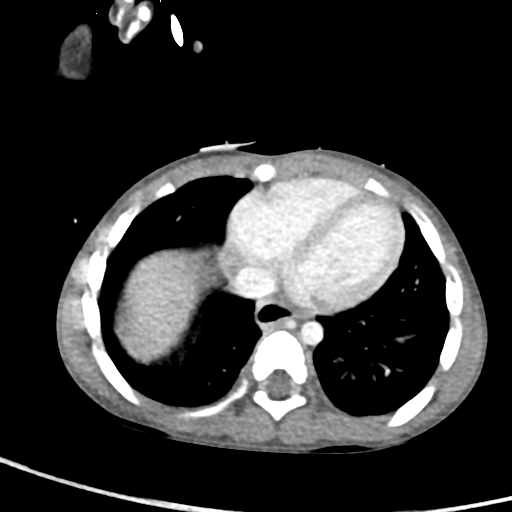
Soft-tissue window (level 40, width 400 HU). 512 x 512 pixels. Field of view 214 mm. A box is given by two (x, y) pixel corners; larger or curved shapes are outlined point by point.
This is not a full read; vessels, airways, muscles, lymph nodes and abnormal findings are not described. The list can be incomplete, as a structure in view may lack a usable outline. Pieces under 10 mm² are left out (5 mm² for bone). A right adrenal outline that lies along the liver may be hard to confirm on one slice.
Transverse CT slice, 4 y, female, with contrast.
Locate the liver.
Outline (199, 248) (214, 251) (223, 276) (222, 283) (203, 296) (185, 335) (172, 351) (153, 361) (139, 362) (124, 348) (114, 328) (116, 309) (131, 271) (140, 260) (151, 254).
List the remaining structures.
Spinal canal: (267, 370)-(292, 399)
Right lung: outline (216, 176) (241, 178) (251, 183) (251, 187) (229, 210) (219, 239) (163, 247) (137, 259) (121, 282) (112, 312) (111, 330) (128, 357) (146, 367) (170, 368) (175, 364) (180, 366) (194, 352) (204, 332) (208, 305) (217, 293) (253, 303) (253, 321) (260, 335) (228, 390) (208, 403) (171, 405) (131, 385) (110, 356) (100, 314) (102, 284) (109, 258) (137, 216) (189, 182)
Left lung: outline (405, 216) (410, 217) (419, 230) (443, 277) (447, 330) (433, 372) (414, 395) (384, 413) (355, 415) (336, 405) (320, 381) (314, 364) (314, 351) (324, 340) (326, 329) (319, 319) (322, 316) (337, 318) (363, 304) (388, 281) (400, 265) (404, 251) with a hole (416, 332) (417, 335) (404, 344) (391, 339) (396, 334) with a hole (372, 361) (386, 363) (393, 371) (385, 378) (377, 365) (369, 364) with a hole (345, 369) (354, 371) (357, 378) (354, 383) (348, 376) (342, 380) (339, 378)
Heart: outline (294, 177) (340, 180) (378, 196) (399, 212) (404, 239) (395, 266) (371, 295) (351, 307) (319, 313) (276, 296) (239, 295) (232, 289) (222, 268) (219, 254) (227, 236) (228, 217) (236, 203) (260, 184)
Esophagus: (255, 298)-(309, 329)
Bones: outline (105, 247) (107, 250) (107, 254) (105, 257) (105, 268) (100, 285) (95, 292) (95, 300) (99, 313) (99, 334) (98, 336) (92, 337) (83, 323) (84, 318) (81, 299) (86, 292) (89, 293) (90, 297) (92, 295) (91, 288) (86, 281) (88, 270) (87, 263) (96, 251) (98, 250) (101, 256) (104, 252); outline (94, 345) (98, 349) (102, 349) (108, 356) (117, 371) (130, 388) (137, 400) (137, 403) (126, 398) (114, 387) (105, 376) (93, 353); (105, 207)-(138, 246); (156, 183)-(174, 196); outline (245, 381) (245, 390) (243, 393) (240, 396) (230, 400) (218, 411) (209, 415) (187, 415) (208, 408) (212, 408) (226, 401) (244, 385); (252, 331)-(307, 383); (254, 164)-(274, 180); outline (258, 391) (265, 392) (266, 396) (273, 401) (284, 401) (289, 399) (294, 394) (297, 394) (304, 398) (305, 402) (301, 405) (290, 409) (279, 419) (276, 419) (254, 400) (254, 396); (365, 179)-(387, 195); outline (430, 386) (433, 387) (431, 397) (427, 403) (413, 417) (399, 425) (389, 425) (391, 419) (402, 406) (425, 388); outline (413, 206) (419, 208) (425, 214) (435, 229) (444, 251) (443, 263) (439, 260) (431, 249) (422, 233) (419, 224) (410, 212) (410, 209); outline (456, 318) (461, 326) (460, 343) (454, 360) (451, 365) (447, 369) (445, 369) (440, 361) (440, 356) (448, 332) (451, 328) (454, 328) (456, 326); (446, 266)-(462, 315)
Skin surface: outline (306, 149) (344, 152) (392, 170) (417, 187) (448, 223) (472, 271) (486, 319) (483, 364) (465, 398) (437, 424) (404, 443) (381, 449) (334, 448) (306, 453) (247, 451) (179, 441) (122, 419) (95, 403) (74, 381) (64, 364) (58, 347) (56, 316) (67, 272) (102, 216) (141, 179) (190, 154) (231, 155) (244, 152) (260, 155)